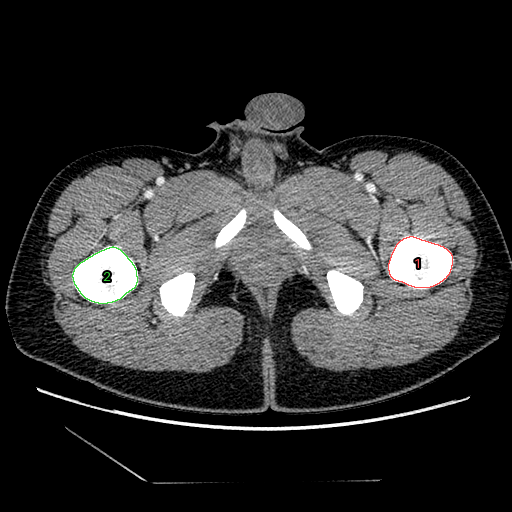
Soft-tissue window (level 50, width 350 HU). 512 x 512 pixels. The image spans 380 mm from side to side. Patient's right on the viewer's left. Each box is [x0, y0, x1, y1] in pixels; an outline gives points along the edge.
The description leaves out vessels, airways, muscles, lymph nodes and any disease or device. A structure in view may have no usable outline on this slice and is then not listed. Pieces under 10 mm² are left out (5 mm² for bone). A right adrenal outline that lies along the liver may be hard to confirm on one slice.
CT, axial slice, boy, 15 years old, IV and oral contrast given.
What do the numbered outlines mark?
1: left proximal femur
2: right proximal femur
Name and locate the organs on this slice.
Right proximal femur: outline 112,246 120,249 134,265 137,276 136,285 115,301 107,303 91,301 85,298 74,284 72,277 74,268 93,254. Left proximal femur: outline 409,236 443,246 451,253 452,265 446,278 430,287 414,287 395,280 390,276 388,263 391,254 396,244. Other bones: [160, 272, 195, 316]; outline 242,211 245,213 245,221 243,226 229,241 223,245 217,245 216,239 222,228; outline 276,211 279,212 302,232 309,243 309,246 307,248 298,246 279,228 274,220 274,213; [327, 270, 363, 314]. The outer skin contour is at outline 274,92 289,95 301,104 303,136 319,148 357,136 402,136 433,144 464,166 489,203 510,248 510,292 493,343 444,376 404,395 355,409 303,415 269,411 258,415 216,416 160,409 107,393 27,356 14,338 6,309 6,293 22,237 39,198 51,180 78,158 108,148 144,144 197,152 211,142 218,125 239,117 255,97.